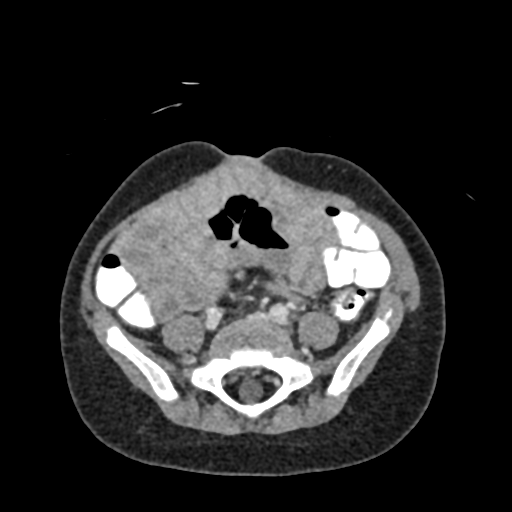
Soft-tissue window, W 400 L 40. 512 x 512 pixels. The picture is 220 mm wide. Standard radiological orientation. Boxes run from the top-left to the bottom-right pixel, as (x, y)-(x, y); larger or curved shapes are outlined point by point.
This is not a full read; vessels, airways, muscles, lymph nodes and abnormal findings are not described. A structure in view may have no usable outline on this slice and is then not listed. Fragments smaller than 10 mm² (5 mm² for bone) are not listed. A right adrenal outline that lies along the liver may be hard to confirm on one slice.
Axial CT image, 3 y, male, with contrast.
Structures:
The small intestine is at outline (232, 165) (259, 168) (302, 194) (334, 202) (364, 220) (374, 230) (389, 262) (391, 272) (384, 286) (373, 289) (349, 282) (335, 288) (326, 286) (305, 301) (295, 301) (264, 284) (267, 271) (263, 267) (239, 267) (232, 272) (225, 292) (216, 303) (158, 324) (147, 292) (122, 263) (121, 255) (111, 248) (112, 243) (125, 227) (144, 214) (198, 179). Large intestine: outline (108, 251) (120, 256) (123, 267) (146, 294) (155, 321) (154, 327) (146, 328) (129, 325) (117, 316) (116, 309) (113, 306) (102, 303) (97, 299) (94, 285) (96, 268) (100, 257); outline (350, 284) (355, 284) (368, 288) (374, 291) (376, 295) (367, 302) (359, 317) (351, 322) (345, 322) (337, 318) (331, 312) (329, 307) (329, 301) (330, 297) (336, 290). The bones are at outline (113, 326) (118, 328) (125, 338) (136, 349) (164, 371) (177, 394) (175, 398) (171, 400) (161, 398) (155, 392) (150, 381) (144, 373) (127, 356) (112, 347) (107, 342) (108, 330); outline (241, 350) (265, 350) (275, 358) (285, 356) (291, 358) (308, 366) (312, 378) (255, 416) (250, 416) (234, 408) (213, 392) (192, 382) (192, 374) (196, 369) (206, 366) (216, 358) (229, 359) (235, 351) with a hole (259, 364) (273, 369) (281, 375) (283, 378) (281, 387) (268, 400) (260, 404) (238, 404) (222, 389) (221, 377) (235, 367); outline (389, 311) (391, 311) (390, 315) (385, 320) (385, 323) (388, 327) (387, 334) (364, 356) (355, 369) (346, 388) (337, 395) (329, 393) (328, 388) (341, 361) (362, 340) (374, 321) (377, 318) (383, 320). Skin surface: outline (185, 142) (207, 143) (239, 154) (255, 154) (283, 147) (345, 158) (381, 183) (427, 239) (444, 284) (443, 348) (435, 387) (425, 411) (414, 427) (387, 451) (361, 463) (320, 472) (286, 476) (205, 474) (159, 467) (129, 458) (99, 440) (80, 417) (66, 381) (59, 335) (60, 299) (70, 259) (85, 230) (122, 181) (149, 157).